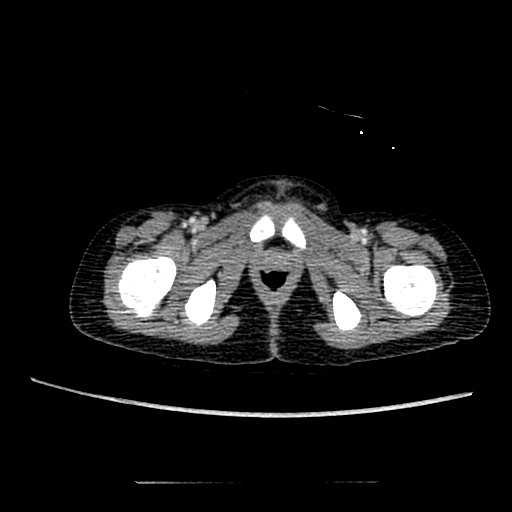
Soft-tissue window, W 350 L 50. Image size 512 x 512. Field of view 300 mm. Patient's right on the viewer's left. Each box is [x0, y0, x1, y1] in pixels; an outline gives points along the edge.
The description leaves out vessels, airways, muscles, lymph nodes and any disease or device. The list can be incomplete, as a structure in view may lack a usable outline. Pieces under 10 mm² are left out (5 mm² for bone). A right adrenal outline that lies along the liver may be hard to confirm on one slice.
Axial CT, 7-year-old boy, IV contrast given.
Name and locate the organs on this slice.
- Right proximal femur: outline 161,256 170,258 173,261 176,268 175,277 168,292 153,307 151,315 141,319 134,315 122,301 118,290 118,283 128,263 141,259 157,259; 8.8 cm²
- Rectum: outline 251,262 265,264 290,264 297,266 300,269 299,277 293,289 281,305 276,307 269,306 257,295 248,274 248,264; 6.0 cm²
- Prostate: outline 269,248 281,248 285,250 290,255 290,260 287,262 267,262 257,257 260,252; 1.4 cm²
- Left proximal femur: outline 392,266 423,266 431,272 435,280 436,291 431,305 423,313 418,315 405,314 387,300 384,292 384,275 387,269; 7.5 cm²
- Other bones: outline 210,280 214,282 216,292 213,309 207,320 203,323 197,324 193,322 186,314 185,305 191,293 196,288; outline 264,216 270,219 273,224 274,231 271,235 264,239 259,241 253,241 250,237 250,232 255,224; outline 289,219 292,219 303,234 305,240 304,247 296,245 283,235 282,230; outline 337,291 340,291 347,296 355,304 360,314 359,321 351,329 340,329 334,318 333,297
- Skin surface: outline 273,174 311,180 324,187 345,210 351,212 415,213 446,225 467,246 485,280 490,302 485,327 470,339 438,349 327,367 280,362 225,366 176,361 114,347 78,330 69,310 72,283 87,246 107,222 125,212 161,204 204,203 243,180